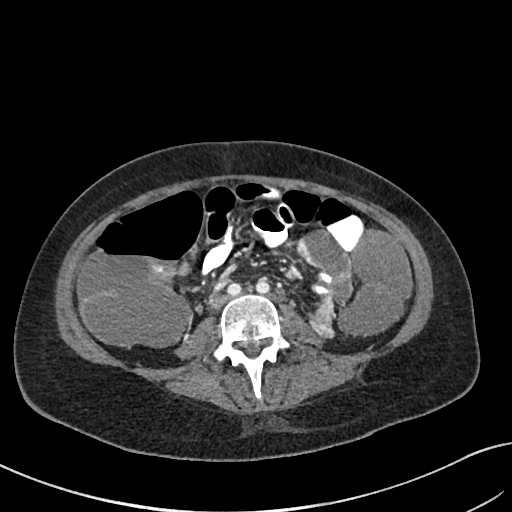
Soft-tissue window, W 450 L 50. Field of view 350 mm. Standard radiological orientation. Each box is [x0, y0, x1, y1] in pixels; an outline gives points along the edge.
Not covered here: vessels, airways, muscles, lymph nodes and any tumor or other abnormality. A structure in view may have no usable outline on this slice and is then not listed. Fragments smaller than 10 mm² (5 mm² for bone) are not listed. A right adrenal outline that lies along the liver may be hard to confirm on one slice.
Axial CT image, girl aged 15, contrast given.
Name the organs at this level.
Large intestine and small intestine.
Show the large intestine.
Outline 182,189 194,190 200,195 204,224 195,243 176,265 171,280 174,290 190,308 181,339 167,348 142,343 120,347 100,341 85,326 78,307 78,272 86,254 111,221 136,206; outline 368,227 387,232 401,245 410,265 412,288 403,312 395,321 376,333 353,336 339,327 337,318 342,308 360,289 351,253.
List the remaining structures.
- Small intestine: outline 245,181 338,198 363,220 365,227 361,237 349,253 353,271 352,293 347,301 335,305 332,339 320,336 306,318 306,311 318,300 311,283 319,269 299,255 297,244 315,226 291,227 286,240 279,246 265,245 252,229 251,213 261,206 274,209 277,206 274,199 241,201 234,207 231,220 233,246 220,266 205,275 177,273 180,262 204,233 205,191 216,184 234,186; outline 233,262 237,264 237,267 231,276 230,282 220,291 216,293 213,292 212,288 216,279 225,268; [285, 264, 302, 281]
- Bones: outline 248,295 261,296 273,305 280,325 280,336 288,344 286,347 277,349 274,362 267,359 263,361 260,375 260,397 258,398 245,366 241,362 233,365 227,355 218,359 214,354 223,342 220,324 225,307 231,301 with a hole 268,336 274,339 273,343 264,348 255,359 246,357 241,351 231,346 233,341 257,340
- Skin surface: outline 231,140 287,142 339,156 390,181 433,217 453,245 471,291 479,368 466,393 440,409 390,425 349,443 311,453 256,461 194,461 126,451 48,419 27,403 18,385 14,366 16,319 34,260 61,215 93,183 135,158 181,144